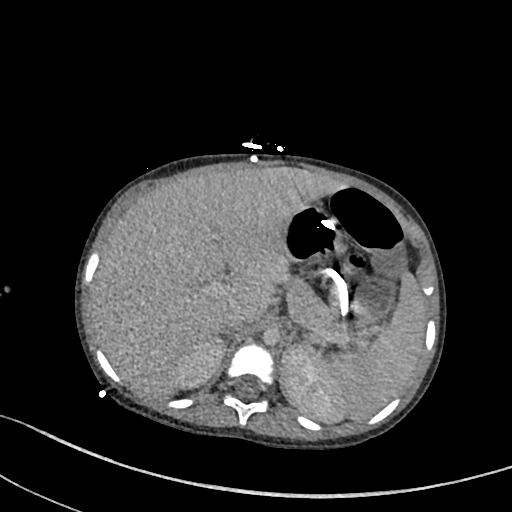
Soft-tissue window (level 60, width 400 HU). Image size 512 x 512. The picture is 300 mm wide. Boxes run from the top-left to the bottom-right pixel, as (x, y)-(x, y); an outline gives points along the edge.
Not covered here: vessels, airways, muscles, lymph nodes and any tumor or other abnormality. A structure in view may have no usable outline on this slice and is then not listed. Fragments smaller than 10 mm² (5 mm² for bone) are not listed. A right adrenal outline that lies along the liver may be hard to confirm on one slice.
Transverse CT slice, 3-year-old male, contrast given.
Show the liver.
Outline (264, 167) (311, 170) (347, 186) (308, 201) (288, 215) (281, 230) (287, 269) (275, 285) (267, 306) (255, 319) (208, 336) (188, 348) (173, 368) (175, 389) (172, 394) (149, 395) (133, 389) (118, 376) (105, 356) (91, 309) (96, 269) (112, 228) (137, 199) (162, 182) (202, 172).
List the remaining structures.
- Spinal canal: (233, 374)-(261, 401)
- Spleen: outline (406, 273) (417, 282) (424, 302) (424, 335) (417, 363) (404, 387) (390, 401) (368, 418) (353, 420) (346, 393) (330, 360) (366, 349) (389, 326)
- Stomach: outline (307, 204) (315, 204) (322, 208) (341, 230) (341, 250) (338, 256) (329, 263) (297, 263) (289, 257) (286, 251) (283, 241) (284, 228) (291, 215)
- Pancreas: outline (297, 278) (314, 291) (336, 322) (348, 324) (348, 342) (334, 343) (329, 341) (320, 334) (300, 326) (292, 318) (285, 296) (290, 283)
- Small intestine: outline (346, 246) (356, 248) (364, 254) (368, 263) (368, 271) (357, 281) (353, 288) (349, 318) (341, 321) (333, 314) (322, 291) (305, 278) (299, 269) (302, 265) (330, 264) (341, 255)
- Large intestine: outline (352, 185) (363, 188) (385, 203) (397, 216) (407, 235) (408, 267) (399, 276) (391, 312) (383, 319) (366, 317) (353, 302) (357, 285) (374, 270) (369, 254) (352, 241) (326, 201) (327, 196)
- Right kidney: (174, 337)-(225, 389)
- Left kidney: outline (297, 342) (312, 346) (337, 378) (347, 404) (347, 415) (341, 421) (325, 424) (304, 417) (292, 407) (282, 393) (278, 383) (280, 357) (287, 346)
- Skeleton: (86, 255)-(97, 280); (98, 353)-(117, 379); (171, 400)-(190, 407); outline (228, 397) (234, 398) (244, 404) (264, 402) (266, 407) (263, 411) (254, 411) (250, 413) (245, 421) (242, 423) (240, 421) (238, 411) (234, 407) (227, 405) (225, 403) (225, 400); (229, 345)-(271, 381); (299, 417)-(318, 429); (371, 401)-(397, 422); (424, 288)-(431, 293); (426, 323)-(435, 347)
- Outer skin contour: outline (245, 150) (316, 158) (383, 182) (415, 209) (435, 246) (446, 303) (445, 333) (439, 362) (417, 403) (392, 427) (357, 445) (336, 449) (288, 449) (209, 437) (164, 425) (111, 399) (98, 383) (84, 353) (74, 308) (76, 275) (88, 235) (103, 208) (129, 182) (159, 166) (187, 157)